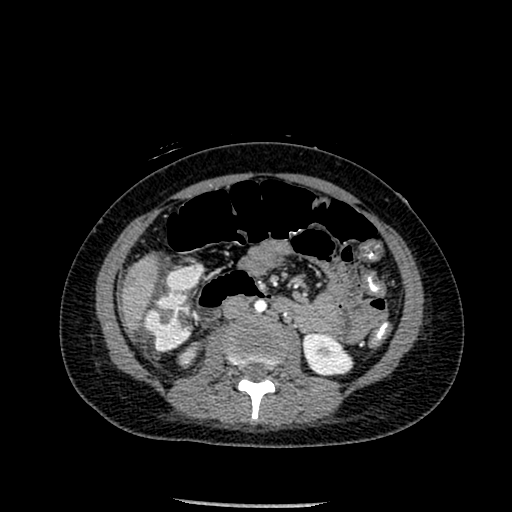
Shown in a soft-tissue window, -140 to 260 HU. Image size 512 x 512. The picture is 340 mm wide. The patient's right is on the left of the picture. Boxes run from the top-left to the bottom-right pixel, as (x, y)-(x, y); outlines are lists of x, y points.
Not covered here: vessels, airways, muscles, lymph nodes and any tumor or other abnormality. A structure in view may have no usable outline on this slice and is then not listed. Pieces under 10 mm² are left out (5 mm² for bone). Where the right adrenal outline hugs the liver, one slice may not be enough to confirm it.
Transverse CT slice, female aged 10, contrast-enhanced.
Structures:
- Liver: (122, 254)-(157, 332)
- Large intestine: outline (189, 263) (199, 263) (204, 267) (204, 272) (188, 299) (187, 319) (192, 333) (175, 349) (158, 352) (154, 348) (154, 337) (145, 325) (145, 315) (161, 295) (167, 274) (174, 268); outline (266, 178) (291, 182) (353, 205) (375, 225) (385, 247) (383, 258) (377, 262) (360, 261) (350, 244) (336, 242) (316, 225) (284, 240) (267, 239) (250, 245) (216, 244) (185, 253) (171, 251) (166, 246) (165, 219) (183, 201) (200, 192) (240, 180); (360, 268)-(386, 297); (368, 320)-(393, 348)
- Right kidney: (178, 344)-(198, 365)
- Duodenum: outline (235, 269) (247, 271) (265, 292) (287, 298) (290, 302) (284, 304) (273, 300) (232, 296) (223, 304) (221, 316) (217, 320) (207, 321) (201, 319) (197, 313) (197, 297) (201, 288) (215, 276)
- Small intestine: outline (309, 228) (321, 229) (338, 246) (351, 247) (362, 290) (370, 298) (385, 300) (387, 304) (387, 317) (376, 322) (357, 341) (345, 342) (322, 331) (301, 332) (296, 326) (286, 307) (294, 301) (310, 302) (326, 286) (325, 273) (311, 261) (291, 254) (277, 268) (260, 277) (237, 265) (252, 246) (267, 241) (285, 242)
- Left kidney: (303, 333)-(351, 374)
- Bones: outline (243, 379) (246, 379) (254, 383) (269, 380) (274, 385) (274, 390) (272, 392) (266, 392) (262, 396) (259, 404) (258, 414) (255, 419) (252, 417) (252, 400) (249, 394) (238, 388) (238, 384)
- Skin surface: outline (238, 142) (296, 142) (346, 158) (400, 194) (436, 241) (459, 292) (463, 313) (463, 349) (449, 390) (427, 415) (414, 424) (369, 441) (319, 447) (236, 447) (149, 439) (110, 423) (72, 385) (60, 349) (60, 301) (72, 262) (89, 232) (125, 191) (152, 171) (196, 150)